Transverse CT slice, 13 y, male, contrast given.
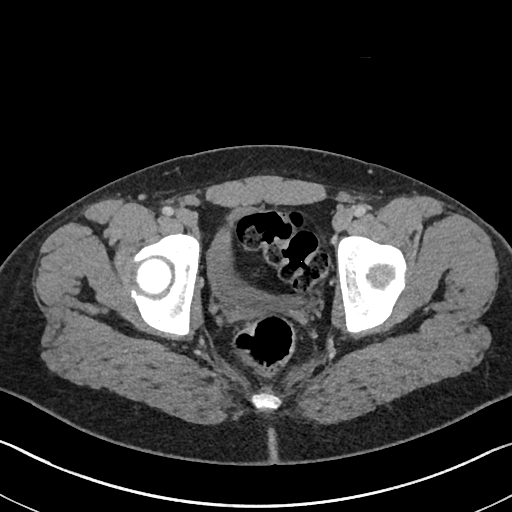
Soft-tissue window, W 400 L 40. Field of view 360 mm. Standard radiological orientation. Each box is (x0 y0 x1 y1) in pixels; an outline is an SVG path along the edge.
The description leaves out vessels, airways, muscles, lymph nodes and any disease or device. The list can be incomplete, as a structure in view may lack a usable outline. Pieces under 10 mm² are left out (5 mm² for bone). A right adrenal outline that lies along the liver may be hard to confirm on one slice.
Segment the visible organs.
Large intestine at outline M268 210H296L307 217L331 257L329 273L321 284L304 293H297L273 268H269L263 277L251 273L249 267L261 263L263 254L246 250L236 238L235 227L243 217Z; 26.8 cm². Urinary bladder: outline M239 207H257L261 210L238 217L232 224L234 261L239 277L251 287L271 296L304 297L307 302L303 306L277 312L225 301L214 293L208 280L207 252L228 214Z; 16.7 cm². Rectum: outline M266 314H278L286 318L293 326L296 336L293 352L279 374L273 379H263L255 375L237 358L232 349L234 337L252 322Z; 15.0 cm². Right femoral head at (136 258 171 295); 5.4 cm². Left femoral head at (376 270 388 283). The other bones are at outline M174 234L188 235L194 238L199 246L197 270L189 308V326L185 334L170 333L151 326L142 317L131 294L133 290L137 295L160 300L169 293L175 281L174 264L162 255H150L137 261L134 258L146 246Z; (253 395 281 407); outline M350 236L364 237L379 244L393 246L400 251L405 262L404 286L390 314L381 323L356 332L350 331L346 325L338 268L339 243Z with a hole M379 269H384L389 274V279L383 284L375 279V272Z. Skin surface at outline M248 144L313 148L389 168L454 198L509 241L510 398L431 435L367 455L310 465L227 467L165 459L118 447L77 431L32 405L2 393L1 261L54 214L118 178L179 156Z.